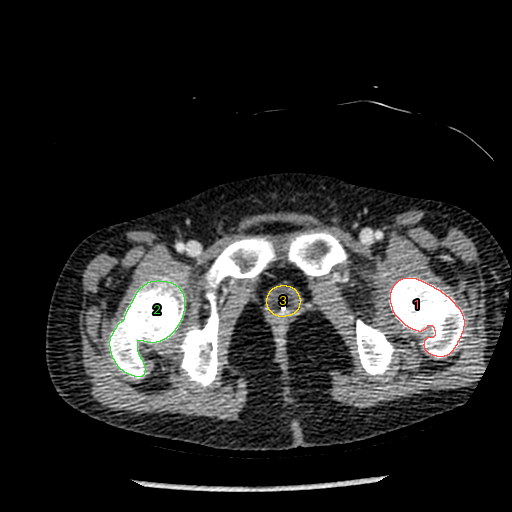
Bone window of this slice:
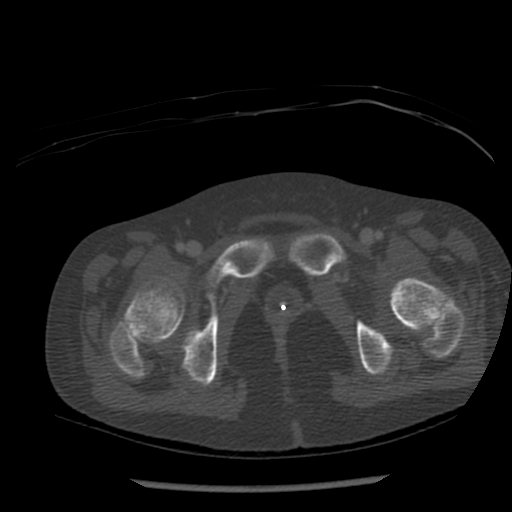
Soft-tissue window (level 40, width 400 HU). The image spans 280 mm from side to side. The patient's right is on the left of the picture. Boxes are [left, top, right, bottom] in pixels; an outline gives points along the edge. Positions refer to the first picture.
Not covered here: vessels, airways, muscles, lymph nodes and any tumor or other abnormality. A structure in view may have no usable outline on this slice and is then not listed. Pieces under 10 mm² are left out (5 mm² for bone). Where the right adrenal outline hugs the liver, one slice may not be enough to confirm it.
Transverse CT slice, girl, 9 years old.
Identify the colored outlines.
1: left proximal femur
2: right proximal femur
3: urinary bladder
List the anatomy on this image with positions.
Urinary bladder: outline 280,285 286,285 294,288 300,298 298,309 290,315 275,315 267,307 266,298 269,291 272,288
Rectum: [272, 318, 283, 334]
Right proximal femur: outline 156,280 171,282 180,288 184,296 184,311 175,330 166,338 156,342 137,341 137,350 145,365 145,371 142,376 134,376 117,366 110,352 109,340 117,324 124,318 138,289 147,282
Left proximal femur: outline 402,278 416,278 433,286 448,296 460,309 464,319 463,331 449,354 436,356 424,349 424,340 435,334 431,325 418,331 405,325 394,314 390,303 390,292 393,285
Other bones: outline 209,293 214,296 215,312 218,317 218,364 215,377 210,383 204,386 191,379 188,372 182,367 185,353 181,346 188,332 194,329 202,330 208,322 212,312 212,305 207,295; outline 246,239 263,240 267,242 273,253 273,258 253,277 237,278 226,275 217,285 208,283 204,278 204,275 223,251 231,244; outline 320,233 328,234 333,237 343,250 345,258 334,264 327,273 322,275 310,275 290,259 290,247 297,238 303,235; outline 358,320 382,333 392,347 393,351 391,353 391,358 386,366 387,369 381,373 371,374 366,371 361,363 357,350 358,345 356,339 356,323; [424, 326, 434, 336]
Skin surface: outline 275,173 319,174 369,188 445,202 470,213 486,227 510,259 510,299 487,364 468,397 445,413 373,439 269,452 221,451 141,435 106,425 68,404 54,387 48,371 46,325 56,282 75,248 102,228 161,210 214,186